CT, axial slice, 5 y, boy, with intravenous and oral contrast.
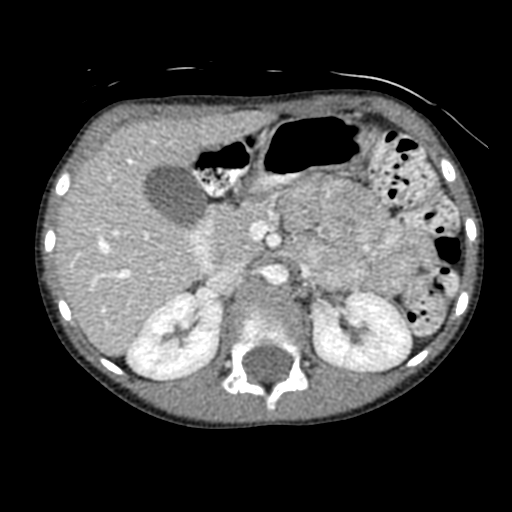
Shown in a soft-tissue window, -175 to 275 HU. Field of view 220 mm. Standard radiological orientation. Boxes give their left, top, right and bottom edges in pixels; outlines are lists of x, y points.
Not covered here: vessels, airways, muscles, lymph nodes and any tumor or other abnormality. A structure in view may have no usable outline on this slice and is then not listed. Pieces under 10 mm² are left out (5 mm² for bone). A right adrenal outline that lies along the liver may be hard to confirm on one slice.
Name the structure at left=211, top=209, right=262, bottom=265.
Pancreas.
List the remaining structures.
Liver: outline (248, 110) (272, 114) (273, 117) (233, 139) (207, 146) (190, 161) (155, 164) (143, 175) (140, 190) (145, 201) (158, 215) (185, 232) (202, 262) (202, 271) (195, 280) (170, 294) (150, 311) (122, 351) (115, 355) (102, 352) (80, 326) (56, 268) (60, 215) (75, 179) (107, 138) (129, 126) (158, 120) (202, 119)
Right kidney: outline (198, 287) (217, 292) (221, 299) (222, 322) (213, 358) (196, 371) (174, 380) (157, 380) (135, 373) (126, 363) (125, 356) (145, 320) (172, 297) (181, 292) (193, 293)
Gallbladder: outline (161, 166) (181, 168) (189, 172) (202, 186) (207, 199) (207, 208) (202, 218) (194, 225) (184, 225) (168, 219) (146, 199) (143, 190) (144, 180) (152, 169)
Duodenum: outline (213, 202) (224, 203) (226, 207) (218, 211) (212, 217) (209, 225) (210, 247) (213, 261) (216, 267) (213, 275) (209, 277) (204, 275) (203, 273) (204, 263) (192, 242) (190, 237) (190, 231) (206, 216) (209, 209) (209, 205)
Large intestine: outline (250, 132) (258, 134) (260, 138) (251, 163) (237, 185) (227, 195) (212, 197) (201, 180) (190, 169) (193, 162) (206, 149) (232, 142); outline (372, 123) (394, 127) (423, 146) (460, 214) (463, 252) (459, 287) (446, 320) (429, 337) (419, 338) (413, 333) (401, 299) (415, 277) (434, 268) (437, 253) (427, 234) (406, 227) (370, 188) (366, 156) (368, 127)
Spinal canal: left=243, top=346, right=291, bottom=382
Stomach: outline (322, 113) (342, 114) (364, 127) (366, 139) (361, 158) (347, 167) (313, 170) (265, 193) (249, 194) (244, 191) (244, 182) (274, 127) (285, 120)
Small intestine: outline (319, 171) (342, 176) (367, 188) (402, 227) (429, 240) (434, 254) (433, 265) (413, 275) (398, 293) (389, 296) (368, 290) (326, 291) (292, 260) (281, 257) (278, 249) (286, 231) (276, 204) (295, 183)
Left kidney: outline (358, 292) (387, 300) (405, 320) (412, 346) (407, 357) (398, 365) (384, 371) (361, 372) (334, 366) (317, 354) (312, 337) (311, 303) (323, 299) (336, 304)
Bones: left=44, top=230, right=55, bottom=251; left=56, top=174, right=69, bottom=195; left=59, top=300, right=71, bottom=320; left=101, top=359, right=122, bottom=373; outline (252, 314) (262, 320) (261, 324) (264, 327) (260, 329) (263, 332) (266, 330) (269, 332) (277, 330) (279, 333) (281, 330) (283, 338) (296, 348) (299, 357) (298, 366) (307, 383) (304, 389) (284, 391) (273, 403) (273, 408) (268, 407) (267, 399) (274, 388) (289, 377) (295, 361) (295, 356) (282, 346) (280, 340) (276, 341) (265, 334) (257, 342) (255, 340) (253, 342) (254, 345) (242, 356) (241, 365) (246, 375) (246, 381) (259, 386) (263, 391) (262, 394) (241, 393) (239, 391) (231, 393) (223, 386) (224, 381) (233, 370) (233, 347) (244, 339) (241, 336) (244, 332) (244, 322) (246, 320) (253, 320) (255, 318); left=408, top=350, right=427, bottom=365; left=441, top=160, right=455, bottom=181; left=456, top=292, right=468, bottom=315; left=465, top=218, right=476, bottom=240
Skin surface: outline (336, 87) (378, 89) (416, 107) (443, 135) (469, 180) (482, 221) (483, 270) (475, 309) (459, 340) (432, 372) (402, 395) (366, 413) (328, 423) (227, 429) (189, 427) (150, 415) (116, 396) (89, 374) (59, 339) (46, 312) (36, 274) (35, 232) (40, 203) (52, 172) (74, 137) (100, 109) (129, 98) (178, 94) (263, 95)